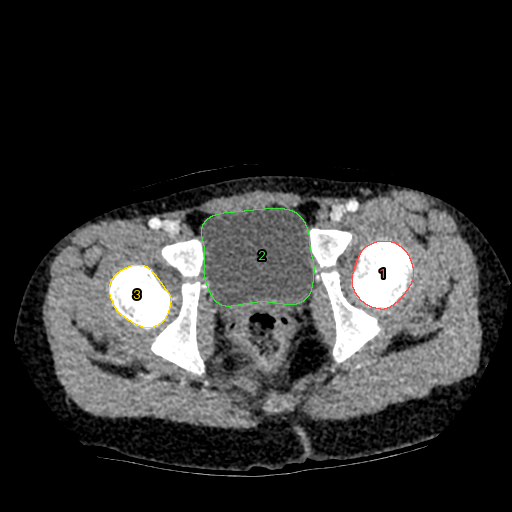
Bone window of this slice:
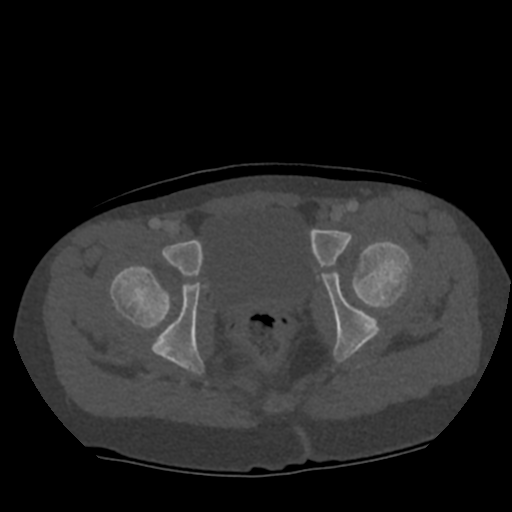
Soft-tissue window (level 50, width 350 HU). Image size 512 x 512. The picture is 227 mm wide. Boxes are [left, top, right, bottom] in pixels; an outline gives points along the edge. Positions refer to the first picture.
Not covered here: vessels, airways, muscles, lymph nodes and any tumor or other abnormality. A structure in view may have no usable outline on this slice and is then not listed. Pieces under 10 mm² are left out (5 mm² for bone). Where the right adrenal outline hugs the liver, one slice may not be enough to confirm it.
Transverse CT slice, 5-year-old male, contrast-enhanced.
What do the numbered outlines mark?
1: head of the left femur
2: bladder
3: head of the right femur
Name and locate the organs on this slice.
- Head of the right femur: outline 131,265 144,265 151,269 171,297 168,313 158,325 153,327 137,325 121,315 112,303 109,294 110,281 117,272
- Bladder: outline 264,208 292,210 305,222 314,265 311,291 296,304 258,301 221,305 211,296 204,278 202,224 215,214
- Rectum: outline 256,306 282,310 291,315 298,324 289,345 287,357 273,373 262,371 228,338 225,332 225,326 229,321
- Head of the left femur: outline 376,241 391,241 401,246 409,255 413,267 413,279 408,289 397,302 384,309 365,304 359,299 352,287 352,273 361,250
- Remaining bones: outline 196,282 200,284 195,327 197,350 203,363 201,373 188,370 156,354 151,349 156,338 180,313 183,300 182,285; outline 194,239 201,244 201,265 197,275 185,276 175,266 167,261 162,255 162,250 166,246; outline 312,229 338,230 341,232 347,232 351,234 351,239 344,250 336,258 335,263 333,265 325,265 322,267 320,266 311,249 310,231; outline 333,271 339,275 340,290 346,301 351,306 375,318 380,329 359,349 342,361 338,361 333,353 336,343 336,324 331,301 321,276 323,272 331,273
- Body surface (skin): outline 254,174 369,180 410,187 454,206 475,224 489,242 510,275 510,302 477,382 451,419 433,436 409,447 368,457 310,462 276,469 216,471 145,461 91,445 79,438 47,402 23,360 16,338 22,297 46,254 69,232 114,208 207,182